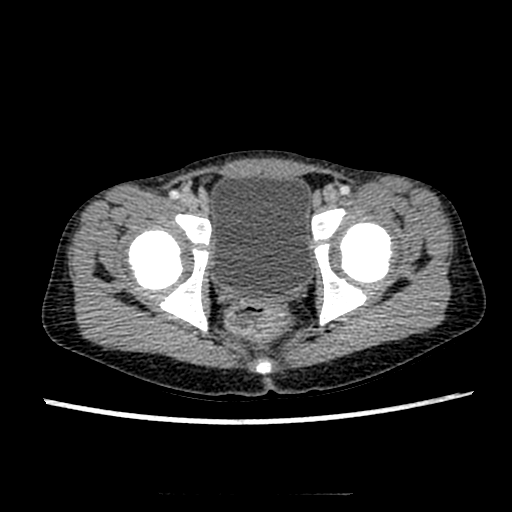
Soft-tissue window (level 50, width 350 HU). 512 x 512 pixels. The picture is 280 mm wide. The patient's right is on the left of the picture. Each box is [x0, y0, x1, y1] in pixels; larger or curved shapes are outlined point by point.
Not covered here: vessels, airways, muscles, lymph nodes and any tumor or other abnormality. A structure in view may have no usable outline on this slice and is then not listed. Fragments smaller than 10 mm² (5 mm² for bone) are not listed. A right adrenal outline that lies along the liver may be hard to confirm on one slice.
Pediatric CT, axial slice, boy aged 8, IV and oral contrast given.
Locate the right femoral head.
At [130, 232, 181, 288]; 7.1 cm².
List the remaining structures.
- Urinary bladder: outline 223,179 296,179 306,184 309,190 307,213 313,271 301,287 278,296 248,297 226,291 214,281 211,267 216,246 211,197; 32.9 cm²
- Rectum: [223, 299, 292, 346]; 7.2 cm²
- Left femoral head: [340, 223, 390, 282]; 7.3 cm²
- Other bones: outline 195,249 206,251 208,253 201,284 201,304 207,328 205,330 176,317 172,313 162,309 160,305 165,298 192,275 194,268 193,251; [175, 214, 211, 244]; [256, 362, 270, 372]; [311, 209, 345, 240]; outline 326,243 329,245 328,262 330,269 340,279 343,279 350,285 361,290 366,299 361,305 325,322 322,325 320,324 320,314 323,305 324,286 320,267 314,251 319,245
- Skin surface: outline 242,150 294,152 353,168 406,176 440,191 461,220 483,284 485,307 478,323 447,343 376,377 341,389 295,396 237,397 185,393 121,373 55,343 44,328 42,305 60,237 75,211 95,194 116,184 168,172 209,156